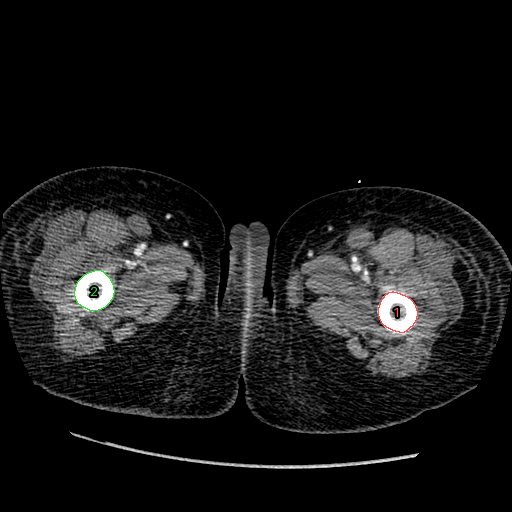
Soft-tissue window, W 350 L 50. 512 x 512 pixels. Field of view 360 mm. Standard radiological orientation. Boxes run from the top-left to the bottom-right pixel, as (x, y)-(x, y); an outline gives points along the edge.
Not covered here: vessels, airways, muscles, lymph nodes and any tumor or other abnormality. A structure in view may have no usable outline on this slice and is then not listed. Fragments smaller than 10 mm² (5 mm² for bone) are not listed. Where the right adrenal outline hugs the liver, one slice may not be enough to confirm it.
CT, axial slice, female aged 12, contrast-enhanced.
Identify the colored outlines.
1: left proximal femur
2: right proximal femur
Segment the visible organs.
Right proximal femur: (74, 270)-(114, 310)
Left proximal femur: (378, 291)-(417, 332)
Skin surface: outline (94, 166) (138, 168) (178, 180) (200, 193) (229, 225) (257, 222) (276, 229) (308, 202) (326, 194) (362, 186) (411, 188) (456, 204) (493, 235) (511, 262) (510, 295) (497, 339) (479, 379) (466, 393) (442, 407) (399, 425) (363, 433) (286, 431) (261, 421) (242, 402) (209, 418) (168, 419) (113, 413) (49, 393) (35, 382) (24, 363) (1, 295) (1, 218) (15, 200) (36, 185) (71, 170)